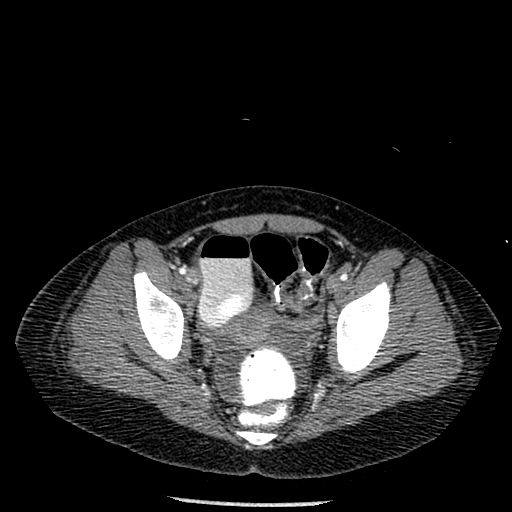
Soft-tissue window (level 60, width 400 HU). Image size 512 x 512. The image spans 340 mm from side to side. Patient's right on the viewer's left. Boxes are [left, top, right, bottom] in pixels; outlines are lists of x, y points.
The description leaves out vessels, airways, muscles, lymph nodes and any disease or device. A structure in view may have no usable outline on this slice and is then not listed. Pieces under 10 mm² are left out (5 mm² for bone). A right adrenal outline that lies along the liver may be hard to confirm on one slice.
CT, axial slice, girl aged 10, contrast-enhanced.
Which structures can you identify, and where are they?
[{"structure": "small intestine", "location": ["outline 215,234 237,234 246,238 255,298 247,310 216,327 207,328 197,319 201,289 197,256 202,242"]},
{"structure": "large intestine", "location": ["outline 274,312 302,329 303,356 307,368 304,390 291,399 256,404 223,400 214,381 216,359 245,352 263,342 272,330 271,315", "outline 267,231 294,238 302,235 313,236 321,240 331,252 327,269 314,284 318,299 298,313 279,311 271,305 270,287 252,260 249,239"]},
{"structure": "rectum", "location": ["[237, 402, 290, 430]"]},
{"structure": "uterus and cervix", "location": ["[210, 311, 271, 353]"]},
{"structure": "bones", "location": ["outline 141,272 145,272 152,284 172,299 182,312 184,320 182,341 179,351 173,358 164,358 153,349 141,327 134,286 134,276", "[238, 431, 275, 444]", "outline 383,282 388,288 389,311 388,325 381,343 376,354 366,366 356,371 346,370 338,361 337,355 338,317 347,304"]},
{"structure": "skin surface", "location": ["outline 259,185 288,186 325,194 387,222 460,272 492,310 497,319 498,333 485,368 459,410 428,442 390,461 328,478 283,480 260,475 218,475 158,463 108,443 61,418 42,396 22,359 16,337 29,304 62,267 99,240 147,214 211,192"]}]